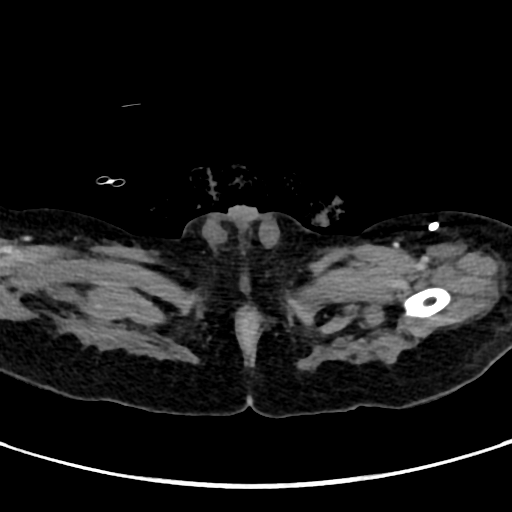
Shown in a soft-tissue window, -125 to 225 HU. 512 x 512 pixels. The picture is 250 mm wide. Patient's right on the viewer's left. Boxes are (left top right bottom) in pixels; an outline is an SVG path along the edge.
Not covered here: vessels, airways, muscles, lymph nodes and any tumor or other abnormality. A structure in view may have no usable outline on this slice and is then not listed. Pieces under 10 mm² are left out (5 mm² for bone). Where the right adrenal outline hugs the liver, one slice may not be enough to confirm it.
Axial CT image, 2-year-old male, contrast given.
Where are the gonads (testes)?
At (202 221 226 243); (259 220 278 248).
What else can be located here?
- Bones: (405 288 449 317)
- Skin surface: outline M240 204L253 206L261 212H286L308 230L323 235L358 234L389 218L438 210L471 212L510 223V353L462 389L423 405L409 409L362 408L303 417H268L249 408L222 417L151 413L112 403L75 401L1 376V206L59 208L92 216L131 232L171 239L177 238L190 220L211 212L223 213Z